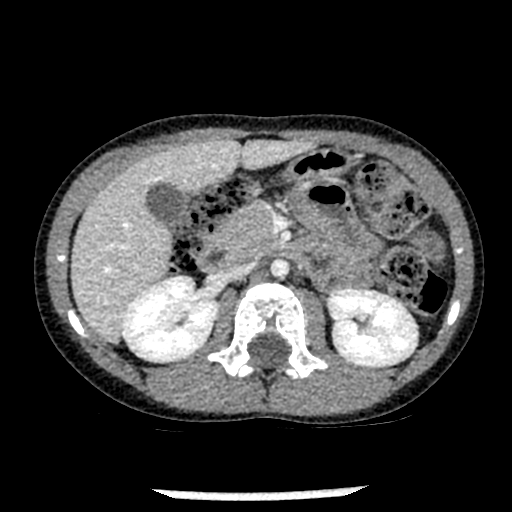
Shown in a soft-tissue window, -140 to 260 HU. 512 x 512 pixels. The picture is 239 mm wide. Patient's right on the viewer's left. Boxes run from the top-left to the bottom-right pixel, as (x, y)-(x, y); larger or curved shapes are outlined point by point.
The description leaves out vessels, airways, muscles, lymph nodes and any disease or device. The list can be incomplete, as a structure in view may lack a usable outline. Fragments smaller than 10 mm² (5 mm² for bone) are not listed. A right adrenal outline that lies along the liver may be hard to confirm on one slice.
CT, axial slice, male aged 7, with intravenous contrast.
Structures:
[{"structure": "liver", "location": ["outline (224, 139) (241, 145) (249, 139) (312, 141) (317, 147) (267, 167) (247, 169) (240, 162) (228, 178) (191, 195) (170, 181) (151, 180) (143, 190) (141, 203) (151, 219) (171, 234) (166, 274) (139, 288) (127, 301) (121, 314) (119, 341) (105, 340) (84, 320) (72, 292) (70, 264) (73, 240) (85, 208) (113, 178) (150, 153) (198, 141)"], "area": "35.8 cm²"},
{"structure": "right kidney", "location": ["outline (182, 275) (192, 278) (195, 283) (190, 301) (193, 306) (206, 300) (218, 303) (207, 339) (198, 350) (175, 361) (152, 362) (137, 356) (124, 341) (121, 332) (128, 304) (145, 287)"], "area": "13.3 cm²"},
{"structure": "gallbladder", "location": ["outline (154, 180) (169, 182) (188, 196) (189, 203) (186, 211) (177, 223) (167, 226) (161, 225) (157, 223) (145, 209) (143, 204) (143, 195) (146, 187)"], "area": "3.5 cm²"},
{"structure": "large intestine", "location": ["outline (237, 170) (255, 178) (260, 187) (253, 189) (252, 200) (248, 205) (225, 216) (213, 228) (206, 247) (196, 256) (194, 262) (195, 267) (202, 273) (201, 279) (196, 281) (192, 275) (183, 273) (168, 275) (173, 243) (170, 229) (184, 220) (195, 195) (210, 186) (226, 181)", "outline (369, 160) (387, 162) (399, 168) (421, 188) (429, 202) (431, 213) (402, 239) (391, 239) (377, 233) (368, 227) (361, 217) (360, 204) (353, 189) (353, 175) (362, 162)", "outline (393, 247) (409, 247) (421, 251) (430, 270) (447, 282) (446, 299) (436, 314) (425, 315) (415, 311) (375, 285) (372, 273) (374, 262)"], "area": "26.2 cm²"},
{"structure": "duodenum", "location": ["outline (212, 242) (221, 244) (229, 251) (232, 258) (232, 264) (229, 268) (223, 271) (209, 274) (200, 270) (196, 265) (196, 261) (205, 251) (208, 245)", "outline (293, 241) (300, 242) (305, 250) (308, 257) (308, 262) (306, 264) (301, 265) (291, 258) (283, 257) (280, 255) (280, 250) (282, 246)"], "area": "2.9 cm²"},
{"structure": "pancreas", "location": ["outline (257, 203) (264, 204) (273, 212) (271, 232) (276, 246) (259, 257) (237, 264) (234, 261) (233, 253) (221, 242) (213, 241) (212, 236) (216, 227) (224, 219)"], "area": "5.6 cm²"},
{"structure": "spinal canal", "location": ["outline (261, 334) (274, 334) (283, 338) (289, 350) (287, 356) (275, 362) (262, 361) (253, 357) (248, 350) (248, 346) (255, 337)"]},
{"structure": "stomach", "location": ["outline (325, 148) (340, 150) (357, 157) (360, 160) (341, 174) (301, 179) (274, 187) (267, 187) (265, 185) (267, 180) (281, 171) (293, 159)"], "area": "4.3 cm²"},
{"structure": "small intestine", "location": ["outline (317, 179) (344, 185) (362, 225) (385, 243) (383, 253) (371, 262) (372, 284) (368, 287) (338, 287) (322, 293) (316, 290) (305, 271) (311, 258) (301, 237) (308, 233) (308, 229) (290, 208) (289, 193) (294, 187)", "outline (421, 228) (433, 229) (443, 238) (445, 242) (446, 252) (443, 260) (440, 263) (432, 263) (420, 248) (408, 241) (409, 237) (416, 230)"], "area": "17.2 cm²"},
{"structure": "left kidney", "location": ["outline (339, 289) (372, 289) (391, 297) (407, 309) (418, 327) (417, 344) (409, 356) (381, 368) (360, 367) (346, 361) (332, 341) (332, 328) (336, 321) (328, 313) (326, 304) (328, 295)"], "area": "12.6 cm²"},
{"structure": "bones", "location": ["(68, 312)-(83, 333)", "outline (259, 284) (284, 286) (297, 298) (305, 320) (307, 350) (322, 360) (325, 367) (314, 369) (304, 377) (292, 376) (288, 372) (291, 367) (291, 345) (272, 328) (258, 332) (248, 342) (247, 364) (250, 371) (245, 375) (232, 375) (219, 362) (209, 358) (211, 354) (230, 345) (238, 306) (248, 290)", "(448, 303)-(459, 322)"]},
{"structure": "skin surface", "location": ["outline (199, 113) (358, 116) (406, 134) (446, 167) (464, 193) (477, 224) (483, 251) (483, 292) (475, 325) (465, 345) (425, 392) (391, 413) (338, 427) (319, 427) (278, 419) (190, 423) (149, 415) (112, 399) (63, 357) (44, 326) (34, 286) (36, 241) (54, 194) (83, 159) (113, 138) (154, 120)"]}]